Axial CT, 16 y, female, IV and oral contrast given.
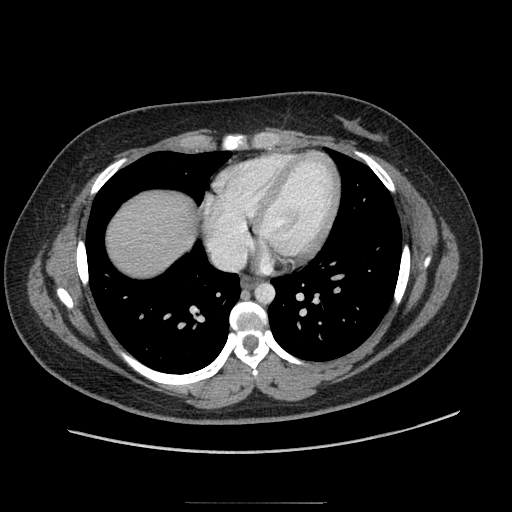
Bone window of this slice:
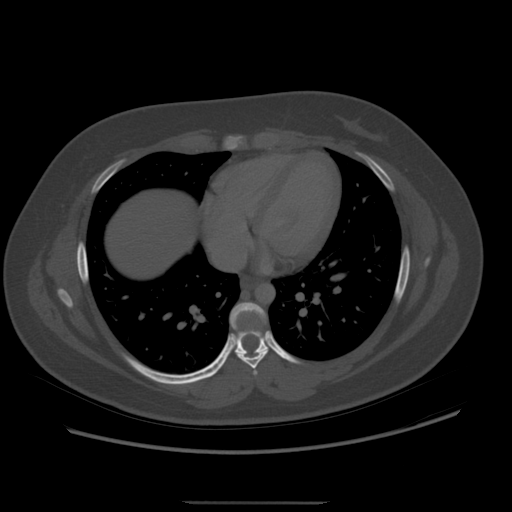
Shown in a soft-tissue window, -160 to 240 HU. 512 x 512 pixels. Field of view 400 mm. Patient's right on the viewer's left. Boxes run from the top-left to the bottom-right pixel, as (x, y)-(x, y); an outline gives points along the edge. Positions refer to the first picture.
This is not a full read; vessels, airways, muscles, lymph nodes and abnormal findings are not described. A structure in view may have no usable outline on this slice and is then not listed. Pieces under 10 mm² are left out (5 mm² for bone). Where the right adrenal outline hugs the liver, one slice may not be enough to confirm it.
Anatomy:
[{"structure": "right breast", "location": ["outline (168, 104) (181, 107) (189, 116) (179, 128) (121, 149) (70, 182) (61, 184) (52, 179) (51, 168) (57, 156) (70, 141) (89, 127) (123, 112)"]},
{"structure": "right lung", "location": ["outline (154, 152) (229, 153) (210, 175) (199, 201) (174, 187) (142, 189) (119, 204) (103, 231) (103, 249) (107, 259) (130, 280) (153, 280) (161, 276) (190, 254) (197, 244) (201, 245) (207, 261) (216, 270) (235, 274) (239, 279) (239, 296) (227, 316) (227, 337) (223, 346) (213, 360) (186, 373) (154, 369) (135, 357) (108, 326) (90, 287) (86, 232) (94, 199) (117, 172) with a hole (193, 303) (206, 318) (194, 330) (191, 328) (194, 320) (187, 310) with a hole (141, 311) (145, 315) (139, 320) (137, 317) with a hole (168, 311) (172, 316) (163, 320) (161, 317) with a hole (179, 321) (186, 322) (181, 330) (176, 327)"]},
{"structure": "liver", "location": ["outline (148, 190) (172, 190) (190, 198) (197, 215) (197, 231) (193, 244) (165, 269) (151, 277) (137, 279) (123, 274) (112, 263) (106, 251) (105, 236) (107, 226) (118, 209) (133, 196)"]},
{"structure": "heart", "location": ["outline (302, 148) (326, 154) (333, 161) (340, 180) (335, 217) (318, 250) (304, 264) (278, 274) (257, 275) (215, 267) (205, 250) (201, 224) (204, 195) (214, 173) (228, 161) (245, 154)"]},
{"structure": "esophagus", "location": ["outline (244, 276) (250, 276) (255, 278) (257, 281) (256, 285) (251, 289) (243, 288) (240, 285) (240, 281)"]},
{"structure": "vertebral canal", "location": ["outline (246, 336) (254, 336) (257, 339) (257, 345) (254, 349) (248, 350) (244, 347) (243, 339)"]},
{"structure": "left lung", "location": ["outline (332, 150) (366, 166) (387, 189) (399, 219) (401, 252) (393, 296) (375, 328) (354, 349) (332, 359) (317, 361) (293, 355) (275, 339) (268, 308) (276, 297) (273, 279) (304, 269) (322, 249) (338, 215) (342, 177) (329, 153) with a hole (341, 271) (346, 274) (343, 279) (338, 282) (329, 279) with a hole (336, 285) (342, 289) (338, 294) (331, 291) with a hole (298, 291) (304, 294) (304, 302) (295, 299) with a hole (315, 291) (320, 293) (323, 309) (319, 304) (310, 302) with a hole (301, 307) (308, 310) (302, 318) (297, 313) with a hole (298, 319) (302, 325) (301, 331) (295, 326)"]},
{"structure": "left breast", "location": ["outline (300, 92) (340, 94) (380, 108) (401, 120) (412, 131) (415, 138) (412, 152) (404, 158) (393, 158) (348, 137) (287, 122) (281, 115) (282, 106) (290, 96)"]},
{"structure": "bone", "location": ["outline (60, 288) (66, 291) (71, 298) (72, 305) (70, 307) (60, 298) (58, 294) (58, 290)", "outline (80, 242) (83, 244) (85, 249) (87, 263) (87, 279) (84, 282) (78, 273) (76, 263) (76, 252)", "outline (120, 160) (124, 161) (103, 184) (93, 192) (91, 190) (92, 186) (97, 178) (107, 168)", "outline (251, 330) (260, 332) (262, 336) (268, 330) (275, 342) (297, 362) (290, 362) (284, 359) (269, 346) (267, 353) (254, 368) (257, 372) (254, 374) (254, 369) (242, 361) (232, 349) (224, 363) (213, 375) (188, 384) (166, 384) (155, 381) (142, 374) (126, 359) (128, 357) (153, 371) (164, 374) (189, 374) (213, 362) (222, 351) (230, 334) (237, 335) (240, 331) (249, 332) with a hole (250, 333) (259, 339) (258, 347) (252, 354) (249, 354) (242, 345) (243, 339)", "(225, 136)-(241, 149)", "outline (242, 302) (252, 302) (257, 304) (264, 311) (265, 315) (264, 317) (262, 317) (253, 311) (241, 312) (235, 321) (237, 326) (235, 329) (232, 327) (230, 323) (230, 315) (234, 307)", "outline (356, 152) (361, 153) (373, 160) (389, 176) (394, 188) (392, 190) (387, 187) (366, 160) (358, 155)", "outline (406, 247) (409, 252) (409, 272) (405, 288) (401, 297) (398, 300) (395, 294) (395, 290) (400, 271) (402, 254) (404, 248)", "(425, 258)-(429, 264)"]},
{"structure": "body surface (skin)", "location": ["outline (282, 92) (329, 92) (382, 108) (409, 127) (461, 186) (479, 229) (482, 267) (473, 310) (450, 349) (412, 382) (365, 403) (302, 419) (242, 425) (192, 425) (143, 417) (89, 397) (48, 372) (26, 348) (14, 327) (2, 286) (2, 261) (18, 217) (60, 151) (97, 122) (136, 108)"]}]